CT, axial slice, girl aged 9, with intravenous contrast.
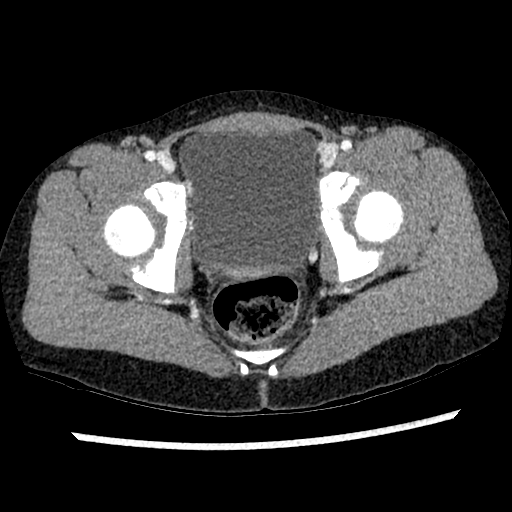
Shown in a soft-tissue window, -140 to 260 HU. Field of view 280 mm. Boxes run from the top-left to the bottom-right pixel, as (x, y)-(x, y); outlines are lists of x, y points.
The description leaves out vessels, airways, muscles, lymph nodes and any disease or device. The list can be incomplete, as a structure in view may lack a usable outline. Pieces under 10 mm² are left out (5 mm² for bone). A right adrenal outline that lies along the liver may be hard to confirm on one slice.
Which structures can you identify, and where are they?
[{"structure": "bladder", "location": ["outline (301, 128) (313, 132) (319, 140) (319, 240) (316, 247) (301, 261) (291, 265) (259, 265) (222, 271) (200, 268) (193, 256) (190, 197) (178, 154) (181, 142) (196, 132) (269, 136)"]},
{"structure": "rectum", "location": ["outline (276, 273) (293, 277) (300, 286) (300, 306) (293, 323) (276, 338) (255, 345) (242, 343) (225, 334) (216, 325) (210, 312) (211, 300) (220, 285)"]},
{"structure": "head of the right femur", "location": ["outline (126, 204) (135, 205) (143, 211) (154, 234) (153, 241) (148, 248) (135, 256) (122, 256) (116, 253) (108, 245) (103, 232) (104, 224) (108, 216) (114, 210)"]},
{"structure": "head of the left femur", "location": ["outline (378, 190) (387, 192) (398, 201) (403, 213) (403, 218) (399, 229) (392, 237) (384, 241) (372, 242) (364, 239) (358, 234) (354, 226) (354, 218) (362, 197) (370, 192)"]},
{"structure": "remaining bones", "location": ["outline (164, 181) (180, 184) (185, 188) (186, 227) (176, 254) (174, 290) (172, 292) (162, 292) (143, 286) (133, 279) (131, 270) (136, 266) (140, 270) (144, 270) (148, 261) (153, 257) (155, 249) (160, 249) (163, 246) (167, 216) (156, 209) (145, 197) (144, 192) (153, 184)", "outline (276, 349) (281, 349) (283, 351) (275, 357) (262, 363) (254, 363) (235, 353) (235, 351) (248, 352)", "(240, 364)-(248, 374)", "(268, 365)-(277, 375)", "outline (335, 171) (347, 172) (360, 181) (348, 199) (337, 207) (341, 215) (340, 220) (343, 229) (353, 236) (359, 250) (382, 252) (379, 256) (378, 265) (372, 271) (343, 282) (339, 280) (336, 257) (320, 216) (323, 209) (319, 182) (323, 177)"]},
{"structure": "body surface (skin)", "location": ["outline (235, 90) (284, 92) (341, 110) (403, 120) (430, 130) (461, 149) (483, 174) (510, 223) (510, 292) (494, 339) (467, 357) (375, 391) (310, 409) (231, 416) (149, 405) (30, 366) (20, 353) (1, 299) (0, 271) (1, 237) (27, 188) (55, 159) (90, 138) (150, 120) (204, 96)"]}]